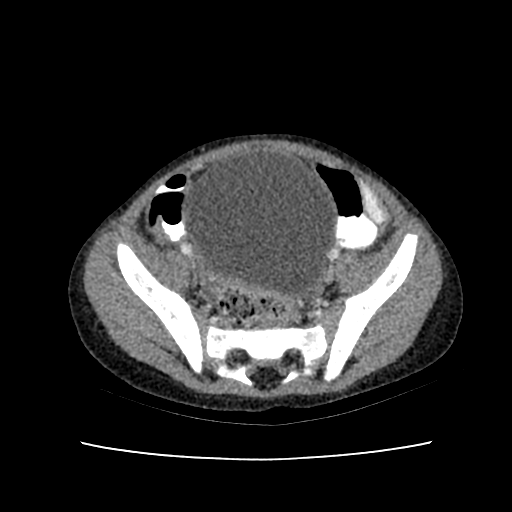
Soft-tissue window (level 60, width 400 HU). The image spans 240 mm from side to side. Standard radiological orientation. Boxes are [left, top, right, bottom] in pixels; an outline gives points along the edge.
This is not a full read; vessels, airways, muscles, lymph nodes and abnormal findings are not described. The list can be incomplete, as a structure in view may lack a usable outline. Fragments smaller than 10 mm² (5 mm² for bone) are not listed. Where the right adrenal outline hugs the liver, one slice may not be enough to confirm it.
Pediatric CT, axial slice, male, 3 years old, IV contrast given.
Anatomy:
Small bowel: outline 180,171 187,171 192,176 192,180 185,190 181,209 185,239 174,246 162,246 146,230 146,207 158,185 168,175; outline 314,160 354,170 385,205 391,216 391,223 373,247 348,249 335,244 337,211 327,186 312,165. Large bowel: outline 218,280 225,280 297,300 301,306 302,319 297,324 281,327 241,327 228,324 216,314 209,296 211,286. The bladder is at outline 255,147 276,148 299,157 319,179 333,206 335,229 325,272 318,288 309,295 286,296 220,277 205,262 188,235 184,208 193,184 219,160. The bone is at outline 120,243 130,248 161,285 179,295 189,306 198,327 202,348 201,368 198,372 192,367 156,313 128,285 117,258 117,247; outline 318,325 323,328 327,346 319,357 307,365 302,351 296,347 287,348 277,358 262,359 251,356 241,347 228,349 223,358 211,357 206,351 206,337 210,326 221,330 253,331 278,328 304,330; [218, 366, 251, 385]; [284, 372, 297, 382]; [304, 368, 310, 374]; outline 407,234 416,235 417,241 412,264 405,279 368,320 339,373 329,380 326,379 331,345 345,310 346,300 365,291 382,274. Body surface (skin) at outline 248,134 293,134 324,142 383,177 422,214 451,256 461,286 459,325 451,344 437,360 399,381 326,405 242,413 204,410 149,395 113,375 89,352 74,324 68,293 72,267 87,239 144,183 183,153 213,140.